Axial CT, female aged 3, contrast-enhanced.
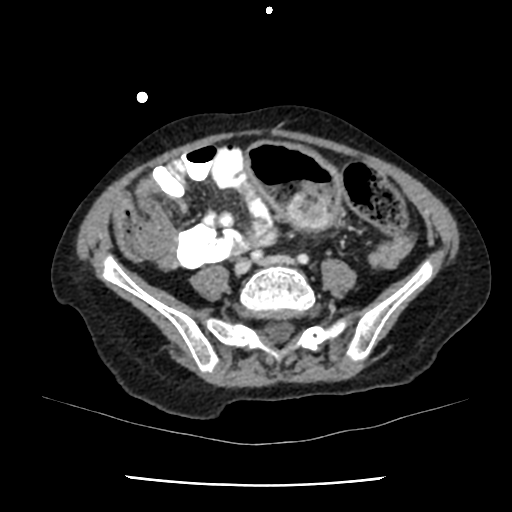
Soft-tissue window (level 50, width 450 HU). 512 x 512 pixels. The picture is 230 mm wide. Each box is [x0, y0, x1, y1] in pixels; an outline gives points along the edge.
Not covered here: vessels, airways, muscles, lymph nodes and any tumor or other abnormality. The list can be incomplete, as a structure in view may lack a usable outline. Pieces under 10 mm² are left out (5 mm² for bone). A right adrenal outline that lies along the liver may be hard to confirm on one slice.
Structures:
- Small intestine: outline 205,144 238,146 245,174 266,205 279,235 269,246 256,247 243,255 189,271 181,265 176,255 176,240 170,233 158,221 138,212 133,188 153,167 with a hole 210,173 221,189 234,188 243,196 249,210 246,231 241,232 234,227 234,218 229,210 218,213 209,207 193,227 181,232 173,226 158,203 159,195 167,196 183,214 186,213 188,204 183,192 189,185 185,177 201,181; 18.7 cm²
- Large intestine: outline 123,189 130,191 136,213 142,218 157,223 174,241 174,255 179,263 177,268 165,271 155,261 133,261 119,250 112,230 112,207 116,195; outline 262,138 296,142 315,149 335,167 339,183 342,167 353,160 367,162 381,172 398,188 405,202 408,227 418,233 410,252 395,269 373,269 367,261 369,252 379,242 392,238 357,216 349,208 341,188 341,210 335,225 328,197 308,179 302,179 300,187 289,196 283,208 284,216 276,215 251,183 246,170 245,151; 25.4 cm²
- Rectum: [285, 181, 332, 232]; 3.5 cm²
- Bones: outline 108,256 146,293 168,307 187,315 194,321 217,358 211,371 202,371 200,369 182,335 167,317 143,299 107,280 103,276 104,261; outline 210,319 218,320 232,326 240,324 248,327 255,332 259,340 267,348 277,354 277,357 269,351 260,347 251,348 248,345 239,346 226,344 222,342 208,328 207,321; outline 270,267 288,268 300,274 313,292 313,303 308,308 301,310 292,308 254,310 243,304 240,297 246,284 258,271; outline 339,322 344,323 342,330 335,336 328,337 320,343 318,343 316,349 310,349 300,344 297,344 304,331 308,328 313,326 319,326 325,331 329,330; outline 426,262 428,262 432,268 431,275 392,311 377,334 368,353 363,358 354,360 347,352 361,318 366,312 401,288
- Skin surface: outline 271,106 304,106 332,114 372,137 449,192 471,217 485,245 490,269 487,297 477,313 448,341 429,367 400,385 349,394 245,401 206,419 163,412 133,397 119,385 98,355 80,317 57,296 52,284 52,263 58,243 70,218 89,192 130,149 157,129 188,116